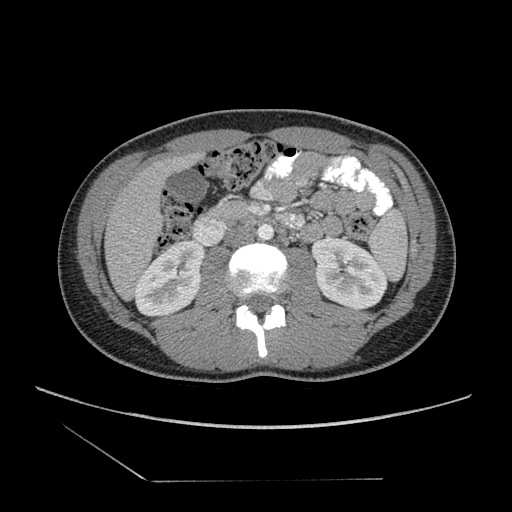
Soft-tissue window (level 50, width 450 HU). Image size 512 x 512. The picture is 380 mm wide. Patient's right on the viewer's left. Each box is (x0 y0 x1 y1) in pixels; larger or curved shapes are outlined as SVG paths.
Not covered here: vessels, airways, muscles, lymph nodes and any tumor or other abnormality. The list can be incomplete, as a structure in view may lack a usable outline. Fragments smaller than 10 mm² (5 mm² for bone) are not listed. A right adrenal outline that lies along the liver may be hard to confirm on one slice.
Transverse CT slice, boy aged 15, with intravenous and oral contrast.
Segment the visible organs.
| Organ or tissue | Where |
|---|---|
| Liver | outline M198 151L205 153L187 167L166 176L158 198L161 224L149 260L137 279L132 298L122 299L110 278L104 252L106 221L117 195L130 180L156 162Z; area 32.5 cm² |
| Gallbladder | outline M185 170H193L199 173L207 184V190L204 196L199 201H186L169 191L165 186L166 180L169 176L174 173Z; area 5.7 cm² |
| Spleen | outline M393 208H397L400 211L407 235L405 268L402 276L397 281H391L388 278L374 257L368 242L379 220L386 212Z; area 11.3 cm² |
| Pancreas | outline M228 200L245 201L248 206V211L242 216L231 217L226 219L216 217L210 213L209 210L218 202Z; area 3.3 cm² |
| Duodenum | outline M200 217L214 218L223 225L224 234L218 242L214 244H204L193 238L192 229L195 222Z; outline M287 209H298L304 214V223L300 228L291 229L280 224L275 220V217L279 212Z; area 6.8 cm² |
| Small bowel | outline M287 147L331 157H356L388 188L393 199L391 207L380 215L363 210L350 211L342 220L339 235H325L304 242L299 236L301 230L308 223L328 215L310 208V197L319 190L337 189L339 185L314 180L300 198L286 204L263 201L249 195L250 188L264 170Z; area 39.4 cm² |
| Large bowel | outline M164 190L184 202L190 204H200L202 209L191 222L189 232L183 240L173 243L155 255L153 251L154 246L164 229V219L161 211V193Z; outline M255 139L273 141L277 146V153L242 190L229 191L198 169L197 164L211 152Z; outline M355 212L370 213L375 217L373 228L367 239L362 242L352 239L346 233L344 227L345 218L348 215Z; area 27.6 cm² |
| Right kidney | outline M185 241H195L204 249V257L199 267L200 285L196 295L187 305L169 315L150 316L139 312L135 302V290L139 278L153 260L170 246Z; area 20.9 cm² |
| Left kidney | outline M324 238L346 240L372 256L386 280L385 290L375 305L353 309L322 293L316 279L317 262L312 253V246L316 241Z; area 21.7 cm² |
| Bone | outline M249 244L258 246H273L285 257L286 264L283 270L279 273H271L267 279V283L272 288H257L249 290L253 283L254 276L245 269L233 271L230 268V259L232 255L241 247Z; outline M275 305H278L283 309L284 323L278 327L266 329L264 331L263 337L265 342L266 353L263 356H261L258 352V342L256 335L251 330L242 329L237 325L236 312L241 306L247 307L261 325L264 323L266 317Z |
| Body surface (skin) | outline M244 108L309 110L376 128L403 143L429 174L451 223L455 274L449 300L438 323L419 346L400 360L370 373L334 381H296L264 375L230 383L180 381L143 373L113 361L94 347L73 323L60 289L58 244L68 207L86 176L112 150L140 134L197 114Z |